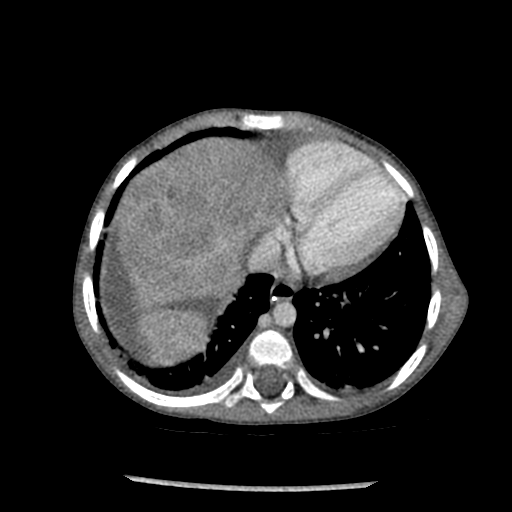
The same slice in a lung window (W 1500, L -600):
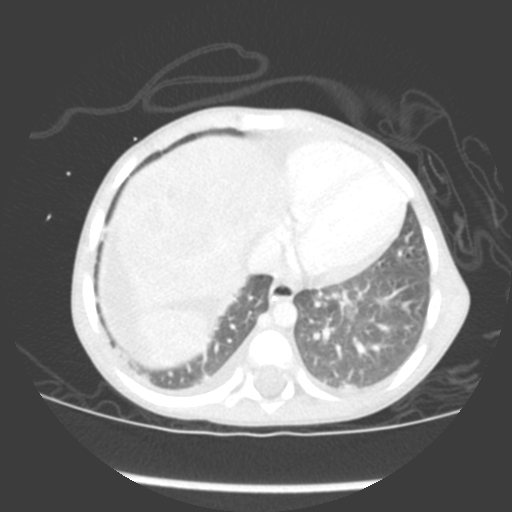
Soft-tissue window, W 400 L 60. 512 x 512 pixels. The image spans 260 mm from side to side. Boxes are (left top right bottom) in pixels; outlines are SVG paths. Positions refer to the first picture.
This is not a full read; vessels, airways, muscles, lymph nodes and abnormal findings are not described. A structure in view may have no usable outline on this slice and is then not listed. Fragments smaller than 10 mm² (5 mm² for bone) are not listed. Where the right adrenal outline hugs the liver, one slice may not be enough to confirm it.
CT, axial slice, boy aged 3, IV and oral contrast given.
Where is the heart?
Outline M315 137L338 140L362 152L397 183L406 202L396 233L372 261L347 277L321 285L293 279L266 256L293 204L288 165L290 153Z.
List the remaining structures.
- Spinal canal: (256 365 283 394)
- Right lung: (92 241 103 289); outline M98 308L100 309V312L105 320L107 329L117 344L114 347L110 344L108 336L100 323Z; outline M126 180V185L113 213V216L110 221L106 224L104 218L110 200L117 188Z; outline M260 272L273 277L279 292L270 298V308L258 318L255 328L242 345L215 374L206 376L193 387L175 391L155 387L130 368V360L149 367H170L202 353L218 317L234 299L248 275Z; outline M226 126H231L240 130L250 132L251 135L249 137L244 138L228 136L202 137L182 145L146 166L134 175L130 176L131 172L137 164L152 151L156 149H161L189 132L211 127Z
- Left lung: outline M408 203L413 206L419 220L429 257L430 296L421 336L399 368L381 381L361 388L348 383L331 387L312 376L300 358L293 336L297 313L292 298L305 287L319 289L339 283L372 263L397 236Z
- Esophagus: (270 278 294 301)
- Liver: outline M207 138L242 140L268 150L281 174L285 206L277 223L252 245L241 282L216 318L205 347L197 354L174 363L152 365L135 358L120 345L102 307L101 276L108 232L130 182L140 171L186 144Z
- Skeleton: (83 277 96 330); (89 212 103 248); (113 159 135 187); outline M238 368L241 370V379L227 395L231 396L237 394L244 387L249 374L252 377L253 387L259 397L254 399L241 394L230 406L226 405L224 398L217 402L197 406L178 407L159 405L145 399L133 391L120 376L121 373L144 388L162 395L190 397L205 394L217 389L226 383Z; (244 115 281 129); (250 330 291 365); (261 402 280 412); (282 382 292 398); outline M301 370L308 380L316 388L331 398H323L309 393L298 379V373Z; outline M385 163L391 166L404 178L411 188L412 195H409L386 169Z; outline M422 346L424 347V352L418 364L403 381L395 387H391V385L406 362Z; (424 228 437 269); (428 292 440 326)
- Outer skin contour: outline M222 108L295 110L329 118L386 147L419 184L465 288L467 305L459 328L434 365L410 389L387 405L352 419L301 425L242 426L172 417L152 411L123 394L103 375L85 348L74 320L73 284L84 227L102 186L118 162L156 132L194 114Z